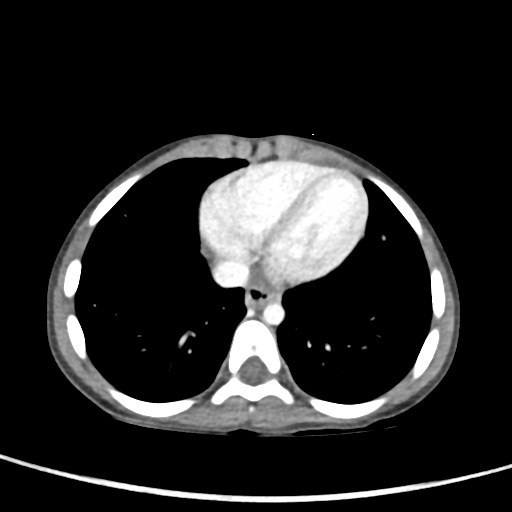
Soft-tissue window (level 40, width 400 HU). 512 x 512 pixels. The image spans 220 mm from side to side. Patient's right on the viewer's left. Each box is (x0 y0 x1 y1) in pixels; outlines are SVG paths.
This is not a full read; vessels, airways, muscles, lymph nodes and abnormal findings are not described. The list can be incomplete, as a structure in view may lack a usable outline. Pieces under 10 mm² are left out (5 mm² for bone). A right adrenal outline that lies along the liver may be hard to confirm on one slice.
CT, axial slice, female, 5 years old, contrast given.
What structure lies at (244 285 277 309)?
Esophagus.
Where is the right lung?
Outline M187 158H236L243 161L242 165L216 177L204 187L195 206V223L197 253L209 277L224 290L241 289L245 312L233 329L227 352L215 376L204 389L180 399L147 401L119 389L90 358L86 336L76 312V293L82 275V259L100 221L135 184L159 168Z with a hole M188 327L198 335L195 339L189 338L177 351L175 344Z.
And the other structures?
- Heart: outline M278 160H298L352 172L363 187L368 202L363 234L338 264L318 277L282 288L259 282L221 286L210 271L200 242L202 196L215 181L238 169Z
- Spinal canal: (240 356 269 385)
- Left lung: outline M366 181L389 199L417 238L429 275L431 316L413 364L396 383L365 401L339 403L317 397L296 382L280 351L278 329L286 319V308L282 302L284 295L301 286L317 290L331 282L366 237L370 216V200L364 186Z
- Bones: (64 260 80 296); (67 315 84 357); outline M134 176L138 177L117 201L95 223L90 224V218L101 201L112 190Z; outline M111 390L143 402L168 403L190 400L192 403L186 409L175 414L169 416L155 417L137 413L129 409L112 395L110 391Z; outline M234 376L242 383L250 386L264 384L274 379L289 393L292 401L290 403H287L276 395H265L258 400H249L237 394L228 396L220 403H214L212 401L214 395Z; (229 320 280 374); outline M313 399L344 405L362 404L381 399H383L384 401L374 410L364 415L353 418H338L317 410L311 403Z; outline M373 178L390 187L405 201L419 222L421 234L403 215L386 193L372 179Z; outline M435 329L438 332V342L434 354L423 372L417 377H414V367L422 346L428 335Z; (431 270 445 317)
- Skin surface: outline M212 134L292 135L338 146L368 162L420 211L439 241L453 273L459 302V328L447 370L417 403L358 431L324 430L288 436L241 432L191 433L117 419L95 405L66 377L48 340L47 292L54 262L69 232L89 204L138 162L175 142Z